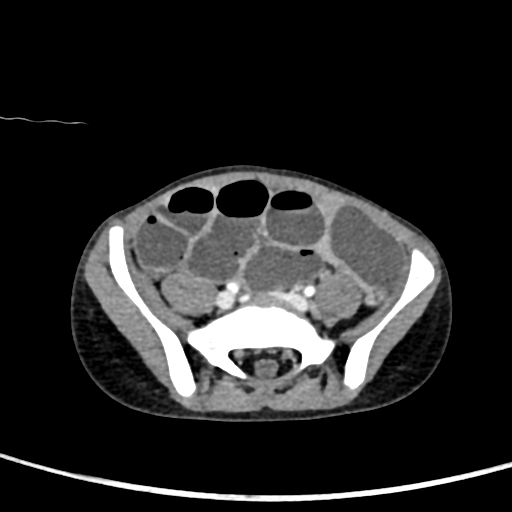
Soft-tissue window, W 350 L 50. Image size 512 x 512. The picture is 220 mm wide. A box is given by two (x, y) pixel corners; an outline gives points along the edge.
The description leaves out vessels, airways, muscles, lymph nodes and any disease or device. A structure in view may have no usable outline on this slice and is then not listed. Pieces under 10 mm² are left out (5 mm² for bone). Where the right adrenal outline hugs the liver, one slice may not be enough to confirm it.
Pediatric CT, axial slice, 5 y, girl, contrast given.
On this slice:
Small intestine: outline (239, 178) (255, 178) (275, 189) (300, 188) (313, 195) (325, 217) (324, 235) (315, 246) (324, 265) (322, 273) (306, 283) (258, 294) (249, 294) (233, 281) (213, 282) (182, 269) (160, 278) (150, 278) (134, 254) (132, 237) (139, 221) (182, 186) (196, 184) (217, 188); outline (343, 202) (355, 204) (369, 213) (392, 232) (403, 246) (407, 257) (407, 270) (396, 292) (370, 286) (332, 253) (331, 220) (335, 210)
Large intestine: outline (319, 197) (332, 200) (338, 203) (329, 221) (328, 234) (329, 250) (331, 254) (346, 265) (357, 277) (369, 287) (375, 290) (381, 290) (384, 294) (384, 299) (381, 304) (376, 306) (369, 306) (366, 303) (363, 292) (356, 280) (339, 267) (322, 258) (319, 254) (317, 246) (326, 234) (326, 215) (318, 202) (317, 199)
Skeleton: outline (115, 226) (119, 226) (123, 231) (122, 242) (125, 263) (135, 290) (150, 312) (174, 333) (180, 343) (195, 385) (194, 390) (188, 396) (180, 394) (174, 386) (169, 374) (166, 353) (156, 330) (122, 289) (112, 272) (109, 261) (109, 232); outline (247, 306) (273, 306) (294, 314) (305, 320) (320, 339) (332, 342) (333, 347) (321, 363) (308, 364) (302, 368) (302, 354) (292, 347) (234, 348) (228, 351) (227, 356) (245, 376) (240, 377) (210, 363) (188, 341) (191, 332); outline (414, 250) (420, 252) (431, 264) (433, 277) (377, 334) (368, 354) (364, 378) (360, 384) (351, 388) (344, 382) (345, 367) (350, 351) (355, 342) (371, 331) (400, 299) (408, 280)
Outer skin contour: outline (227, 167) (278, 168) (335, 182) (406, 219) (431, 240) (449, 277) (452, 317) (443, 354) (433, 372) (417, 389) (383, 407) (346, 415) (293, 421) (219, 422) (143, 413) (119, 403) (93, 381) (77, 353) (70, 321) (74, 275) (89, 239) (116, 212) (200, 173)